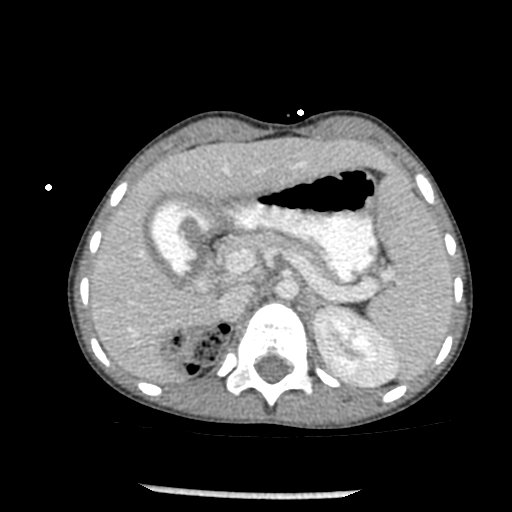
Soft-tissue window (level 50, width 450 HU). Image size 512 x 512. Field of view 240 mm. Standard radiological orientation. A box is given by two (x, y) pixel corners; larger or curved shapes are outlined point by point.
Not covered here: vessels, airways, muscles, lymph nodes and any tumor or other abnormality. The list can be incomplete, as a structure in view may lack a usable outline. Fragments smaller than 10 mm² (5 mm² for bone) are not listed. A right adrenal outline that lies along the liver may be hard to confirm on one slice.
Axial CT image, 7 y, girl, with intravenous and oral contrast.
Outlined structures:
Spinal canal: (256, 355)-(290, 384)
Liver: outline (278, 138) (362, 140) (380, 150) (407, 177) (396, 171) (356, 165) (233, 199) (213, 200) (177, 191) (160, 193) (150, 203) (142, 219) (145, 244) (159, 269) (170, 280) (193, 294) (215, 298) (219, 316) (212, 321) (170, 328) (160, 336) (157, 344) (159, 353) (186, 378) (185, 381) (162, 382) (131, 375) (102, 344) (90, 311) (91, 287) (100, 245) (121, 203) (141, 175) (167, 156) (213, 143) (247, 143)
Spleen: outline (390, 174) (403, 178) (432, 215) (441, 234) (452, 277) (451, 311) (445, 336) (425, 371) (408, 381) (400, 378) (400, 360) (395, 345) (368, 315) (370, 301) (396, 281) (395, 264) (377, 232) (380, 183)
Stomach: outline (347, 170) (367, 170) (378, 187) (378, 201) (372, 218) (377, 259) (351, 285) (333, 283) (303, 249) (274, 232) (226, 230) (215, 234) (207, 242) (193, 272) (183, 280) (167, 273) (150, 247) (145, 221) (154, 203) (162, 197) (179, 196) (223, 205)
Pancreas: outline (230, 234) (271, 234) (278, 236) (291, 243) (301, 253) (287, 247) (274, 244) (245, 244) (228, 250) (223, 254) (220, 260) (217, 254) (217, 245) (223, 237)
Duodenum: (187, 251)-(218, 293)
Large intestine: outline (222, 322) (226, 322) (234, 328) (224, 353) (212, 366) (191, 378) (187, 377) (184, 370) (171, 361) (160, 348) (161, 339) (169, 332) (191, 326) (212, 325)
Left adrenal gland: (305, 285)-(328, 319)
Left kidney: outline (330, 306) (355, 312) (389, 341) (397, 357) (397, 371) (392, 379) (379, 385) (363, 387) (340, 379) (328, 369) (315, 338) (314, 315) (318, 310)
Bones: (80, 278)-(88, 304); (89, 231)-(101, 252); (91, 338)-(109, 365); (110, 182)-(126, 206); (138, 382)-(161, 395); outline (271, 303) (289, 308) (301, 322) (307, 347) (306, 375) (311, 385) (310, 393) (302, 388) (284, 390) (271, 405) (254, 387) (246, 387) (237, 394) (228, 389) (227, 380) (237, 368) (236, 364) (225, 375) (218, 374) (229, 353) (238, 357) (238, 347) (253, 315) with a hole (268, 352) (276, 352) (294, 366) (291, 373) (274, 384) (265, 382) (253, 366) (256, 358); (316, 368)-(339, 387); (383, 385)-(406, 402); (416, 174)-(434, 203); (435, 336)-(452, 364); (444, 234)-(455, 255); (454, 277)-(462, 302)
Skin surface: outline (335, 110) (362, 112) (391, 128) (430, 172) (457, 224) (469, 261) (472, 307) (463, 346) (443, 378) (405, 409) (372, 423) (343, 429) (295, 429) (197, 421) (143, 405) (104, 381) (87, 361) (76, 338) (68, 306) (68, 276) (90, 218) (126, 164) (156, 136) (197, 114) (229, 111) (291, 125) (310, 114)